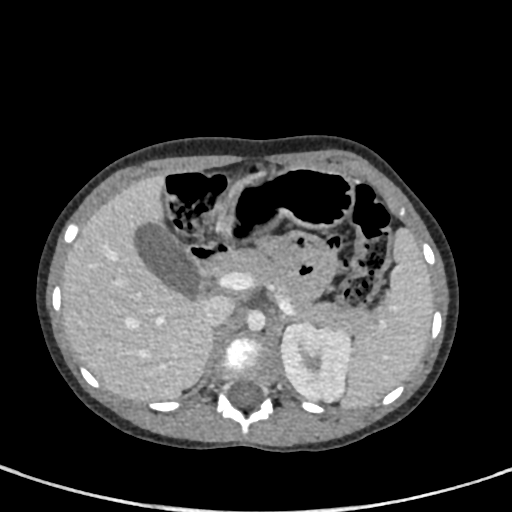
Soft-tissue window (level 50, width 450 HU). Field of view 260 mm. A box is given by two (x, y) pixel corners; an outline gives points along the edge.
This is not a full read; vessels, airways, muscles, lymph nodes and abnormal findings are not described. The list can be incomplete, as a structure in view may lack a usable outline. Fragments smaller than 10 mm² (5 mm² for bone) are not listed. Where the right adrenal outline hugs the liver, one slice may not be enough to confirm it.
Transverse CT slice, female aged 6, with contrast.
On this slice:
The spinal canal is at (227, 381)-(264, 408). The liver is at outline (156, 176) (163, 178) (160, 191) (163, 222) (147, 220) (138, 223) (131, 232) (133, 248) (143, 266) (161, 284) (201, 308) (213, 339) (199, 377) (178, 397) (138, 401) (109, 391) (79, 360) (65, 330) (61, 288) (69, 251) (87, 221) (122, 190). Gallbladder: outline (151, 221) (159, 224) (174, 236) (201, 271) (202, 284) (196, 301) (192, 302) (186, 299) (163, 284) (140, 259) (134, 244) (133, 233) (138, 225). The spleen is at outline (400, 228) (412, 232) (429, 274) (432, 320) (427, 345) (415, 369) (399, 385) (366, 405) (343, 408) (340, 403) (346, 392) (352, 346) (358, 333) (377, 316) (390, 290) (390, 276) (396, 265) (394, 239). Stomach: outline (292, 165) (316, 166) (345, 174) (353, 189) (353, 205) (349, 213) (335, 225) (321, 229) (283, 217) (264, 234) (247, 243) (234, 245) (226, 241) (218, 233) (216, 225) (234, 184) (254, 172) (281, 170). Pancreas at outline (242, 248) (256, 249) (266, 255) (312, 305) (330, 302) (346, 310) (369, 310) (374, 315) (353, 336) (343, 329) (317, 325) (303, 320) (296, 312) (294, 301) (275, 285) (248, 271) (224, 269) (225, 258). Duodenum at outline (217, 237) (221, 238) (233, 246) (235, 249) (227, 254) (221, 263) (224, 273) (209, 278) (205, 276) (202, 269) (187, 247) (190, 244) (202, 244) (211, 241). Small intestine at outline (293, 230) (318, 237) (341, 233) (349, 243) (347, 271) (336, 277) (314, 301) (310, 300) (294, 281) (253, 243) (267, 234) (282, 235). The large intestine is at outline (255, 161) (262, 162) (265, 168) (248, 172) (232, 184) (215, 222) (216, 232) (212, 237) (200, 242) (189, 242) (180, 239) (174, 233) (165, 217) (162, 200) (162, 187) (167, 174) (201, 170) (231, 171); outline (358, 182) (368, 183) (389, 209) (393, 219) (393, 249) (391, 263) (373, 304) (368, 308) (349, 309) (337, 303) (334, 295) (349, 270) (354, 251) (355, 226) (349, 223) (348, 219) (355, 202) (354, 184). Left kidney: outline (299, 323) (317, 329) (328, 327) (339, 330) (350, 337) (345, 390) (341, 400) (309, 400) (288, 380) (282, 362) (281, 340) (288, 325). Bones: (52, 287)-(60, 309); (64, 225)-(77, 241); (81, 368)-(97, 386); (150, 402)-(178, 411); outline (222, 394) (245, 419) (247, 419) (253, 413) (258, 411) (261, 408) (261, 405) (268, 399) (271, 403) (271, 412) (266, 418) (251, 422) (248, 425) (247, 430) (244, 432) (239, 422) (230, 417) (224, 417) (222, 413) (218, 410) (218, 401) (220, 395); (226, 339)-(256, 369); (302, 402)-(322, 412); (384, 387)-(402, 403); (423, 244)-(434, 263); (432, 312)-(441, 337). Skin surface at outline (301, 135) (341, 137) (372, 150) (419, 198) (447, 240) (457, 276) (457, 323) (447, 359) (429, 392) (399, 421) (349, 445) (321, 451) (173, 447) (134, 437) (101, 418) (80, 400) (59, 372) (46, 345) (38, 316) (38, 266) (50, 230) (62, 210) (105, 167) (153, 144) (191, 137) (269, 139).